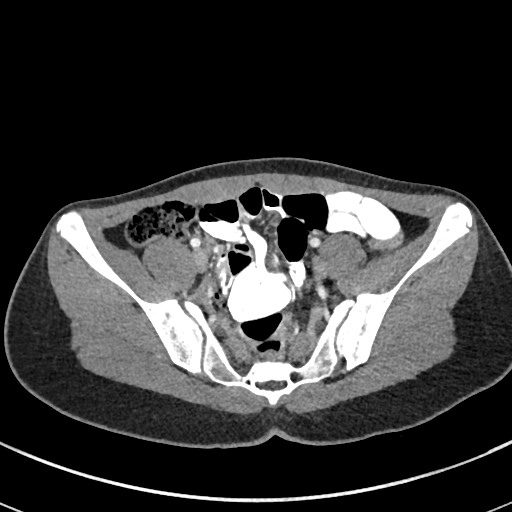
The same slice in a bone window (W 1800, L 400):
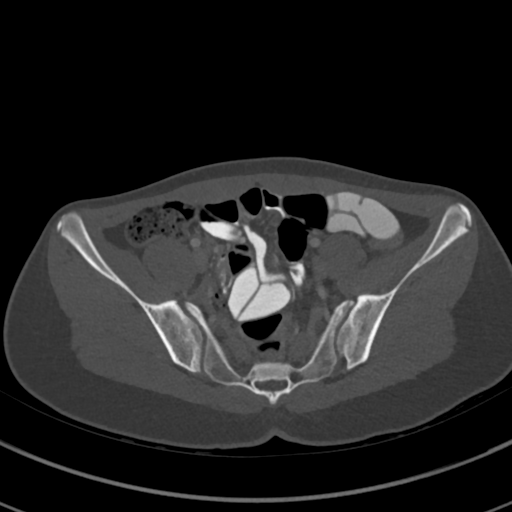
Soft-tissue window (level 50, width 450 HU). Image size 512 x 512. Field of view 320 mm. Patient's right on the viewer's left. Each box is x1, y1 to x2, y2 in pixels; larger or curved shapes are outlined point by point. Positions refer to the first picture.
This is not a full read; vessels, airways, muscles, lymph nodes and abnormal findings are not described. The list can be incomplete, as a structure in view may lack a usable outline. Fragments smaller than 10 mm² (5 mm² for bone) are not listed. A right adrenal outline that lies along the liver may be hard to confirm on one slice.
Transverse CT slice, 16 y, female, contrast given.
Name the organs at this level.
Large intestine, small intestine and rectum.
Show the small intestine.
Outline [252, 186, 283, 195, 357, 192, 382, 203, 395, 216, 400, 229, 387, 239, 364, 238, 351, 231, 311, 229, 307, 238, 308, 250, 303, 259, 308, 287, 302, 301, 260, 317, 243, 319, 234, 331, 228, 331, 216, 320, 214, 264, 219, 254, 229, 251, 232, 244, 202, 229, 198, 223, 199, 208, 204, 203, 234, 198] with a hole [264, 209, 277, 210, 281, 215, 276, 227, 277, 244, 290, 268, 283, 274, 271, 274, 265, 269, 266, 243, 251, 228, 251, 222]; x1=270 y1=252 x2=280 y2=268.
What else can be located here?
Large intestine: outline [170, 199, 187, 200, 198, 207, 197, 218, 188, 226, 188, 237, 181, 241, 173, 236, 163, 235, 142, 247, 130, 245, 124, 237, 124, 228, 127, 220, 141, 208]; x1=237 y1=310 x2=291 y2=345; outline [400, 230, 402, 230, 403, 232, 403, 242, 398, 248, 378, 253, 369, 252, 366, 250, 365, 243, 370, 238, 380, 241, 388, 240, 395, 236]
Rectum: x1=249 y1=337 x2=285 y2=362
Skeleton: outline [457, 203, 463, 204, 471, 214, 471, 225, 466, 225, 468, 231, 412, 272, 401, 284, 385, 311, 367, 359, 347, 369, 346, 358, 340, 354, 335, 336, 333, 347, 337, 360, 331, 373, 320, 380, 298, 385, 288, 394, 282, 394, 274, 404, 265, 396, 242, 386, 228, 386, 216, 381, 204, 371, 207, 336, 199, 324, 202, 337, 200, 371, 191, 372, 174, 363, 137, 301, 96, 271, 56, 229, 63, 215, 75, 212, 104, 261, 140, 299, 150, 303, 174, 299, 194, 321, 185, 302, 196, 305, 229, 365, 243, 378, 258, 362, 287, 363, 294, 368, 305, 365, 336, 306, 345, 300, 355, 302, 361, 293, 381, 294, 391, 290, 427, 249, 446, 209] with a hole [349, 307, 348, 316, 336, 336, 335, 328] with a hole [293, 370, 306, 377, 293, 383, 289, 378] with a hole [270, 379, 285, 379, 288, 384, 273, 392, 260, 390, 254, 385, 256, 381]
Outer skin contour: outline [281, 156, 320, 160, 397, 180, 441, 186, 466, 197, 510, 257, 510, 373, 434, 419, 404, 431, 338, 445, 315, 446, 274, 438, 233, 449, 176, 447, 110, 433, 57, 412, 23, 386, 2, 348, 1, 324, 28, 257, 59, 210, 73, 202, 120, 194, 210, 164]